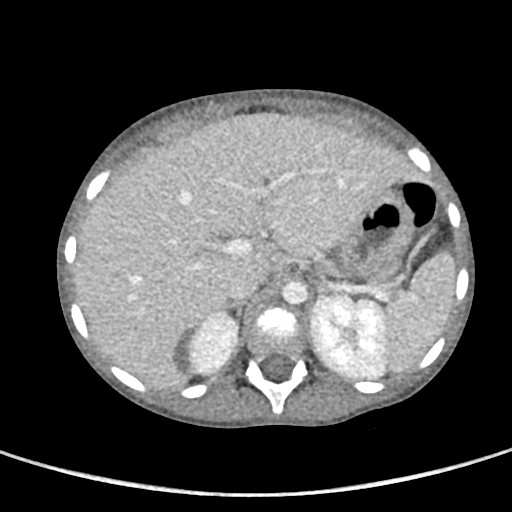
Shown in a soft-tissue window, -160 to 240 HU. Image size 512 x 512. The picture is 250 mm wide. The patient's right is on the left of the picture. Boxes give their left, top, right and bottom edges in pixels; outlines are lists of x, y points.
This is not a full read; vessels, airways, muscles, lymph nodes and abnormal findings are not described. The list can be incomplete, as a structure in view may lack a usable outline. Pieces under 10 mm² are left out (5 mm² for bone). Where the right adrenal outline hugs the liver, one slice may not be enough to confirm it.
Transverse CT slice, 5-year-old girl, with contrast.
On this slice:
Spinal canal at left=261, top=353, right=293, bottom=380. The liver is at outline (254, 115) (301, 118) (373, 140) (397, 151) (431, 183) (404, 180) (382, 188) (331, 251) (316, 258) (287, 257) (265, 284) (250, 275) (233, 275) (225, 287) (229, 303) (185, 328) (173, 347) (171, 360) (187, 379) (187, 385) (177, 390) (154, 389) (104, 356) (93, 341) (73, 278) (80, 226) (100, 194) (136, 161) (198, 128) (221, 120). The spleen is at outline (442, 250) (453, 256) (455, 264) (453, 298) (446, 321) (417, 364) (409, 369) (392, 372) (387, 366) (386, 307) (405, 302) (413, 305) (419, 303) (418, 295) (410, 289) (412, 279) (430, 257). The stomach is at outline (385, 192) (396, 196) (409, 214) (411, 232) (408, 243) (399, 259) (369, 276) (355, 276) (342, 264) (340, 250) (371, 203). The pancreas is at left=369, top=262, right=398, bottom=284. Large intestine at left=401, top=182, right=437, bottom=229. Right kidney: left=188, top=312, right=237, bottom=375. Left kidney: outline (330, 295) (343, 295) (353, 301) (366, 298) (375, 301) (382, 308) (385, 317) (385, 372) (381, 377) (345, 377) (328, 369) (320, 359) (311, 334) (311, 313) (319, 298). The skeleton is at left=65, top=238, right=75, bottom=261; left=72, top=306, right=87, bottom=335; left=87, top=173, right=107, bottom=198; left=113, top=368, right=142, bottom=389; left=183, top=386, right=205, bottom=397; outline (299, 362) (301, 362) (304, 365) (305, 374) (286, 396) (283, 401) (281, 410) (276, 412) (273, 409) (269, 398) (249, 379) (247, 375) (248, 367) (251, 363) (254, 363) (259, 369) (264, 379) (275, 384) (281, 384) (291, 378) (293, 370); left=258, top=308, right=294, bottom=335; left=357, top=382, right=381, bottom=393; left=409, top=149, right=429, bottom=170; left=421, top=340, right=443, bottom=366; left=448, top=205, right=459, bottom=225; left=456, top=271, right=467, bottom=297. The outer skin contour is at outline (267, 88) (320, 90) (356, 98) (393, 117) (425, 145) (455, 189) (467, 217) (475, 271) (469, 315) (457, 344) (441, 369) (414, 394) (387, 407) (325, 426) (210, 428) (175, 421) (124, 397) (82, 355) (66, 324) (58, 293) (56, 257) (60, 231) (88, 170) (104, 148) (132, 123) (181, 100).